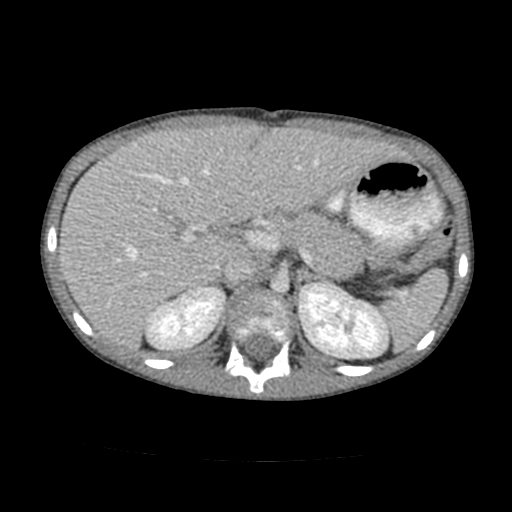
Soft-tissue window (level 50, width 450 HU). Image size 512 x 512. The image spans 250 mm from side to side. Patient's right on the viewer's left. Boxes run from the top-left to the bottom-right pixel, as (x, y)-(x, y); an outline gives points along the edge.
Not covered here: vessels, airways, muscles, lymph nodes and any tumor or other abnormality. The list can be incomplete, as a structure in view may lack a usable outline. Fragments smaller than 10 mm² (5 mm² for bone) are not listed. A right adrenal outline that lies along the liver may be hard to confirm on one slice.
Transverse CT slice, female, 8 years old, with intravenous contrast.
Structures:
- Vertebral canal: outline (255, 335) (267, 335) (270, 336) (273, 340) (273, 349) (270, 355) (265, 359) (258, 360) (249, 356) (243, 347) (245, 341) (248, 338)
- Liver: outline (233, 124) (366, 139) (391, 146) (409, 157) (376, 162) (309, 205) (235, 219) (214, 227) (209, 233) (226, 241) (229, 250) (221, 277) (217, 281) (173, 292) (162, 299) (143, 326) (136, 347) (114, 343) (85, 316) (62, 273) (60, 232) (76, 184) (94, 164) (151, 132)
- Spleen: outline (435, 267) (442, 268) (447, 275) (447, 288) (441, 304) (421, 335) (395, 353) (391, 329) (380, 305) (404, 293) (426, 272)
- Stomach: outline (394, 160) (422, 166) (442, 191) (446, 211) (439, 227) (419, 245) (382, 266) (373, 267) (361, 232) (319, 211) (317, 205) (373, 166)
- Pancreas: outline (298, 211) (316, 212) (353, 229) (360, 236) (365, 248) (362, 269) (345, 279) (330, 278) (316, 270) (313, 257) (307, 250) (288, 247) (278, 226) (269, 218)
- Large bowel: outline (451, 215) (453, 215) (456, 219) (456, 238) (453, 246) (444, 256) (426, 268) (412, 274) (398, 275) (385, 271) (386, 268) (392, 266) (424, 246) (437, 234)
- Left adrenal: (296, 262)-(318, 284)
- Right kidney: outline (199, 287) (217, 287) (225, 295) (223, 309) (210, 333) (196, 344) (182, 349) (161, 349) (150, 344) (144, 330) (157, 308) (167, 300)
- Left kidney: outline (316, 281) (331, 282) (354, 298) (379, 310) (389, 333) (384, 352) (374, 357) (349, 359) (329, 355) (312, 344) (300, 321) (298, 300) (300, 289)
- Bone: (47, 227)-(56, 251); (74, 312)-(91, 334); (145, 359)-(172, 369); outline (286, 342) (287, 364) (289, 366) (289, 373) (287, 375) (284, 374) (282, 376) (276, 376) (266, 379) (262, 385) (262, 391) (258, 393) (250, 389) (250, 382) (245, 376) (233, 375) (230, 370) (227, 369) (227, 364) (230, 358) (231, 351) (233, 348) (235, 348) (242, 357) (243, 365) (245, 367) (249, 367) (255, 374) (258, 375) (265, 368) (272, 366) (274, 358) (281, 351); (338, 365)-(371, 376); (417, 331)-(434, 349); (458, 254)-(467, 276)
- Body surface (skin): outline (214, 107) (294, 109) (362, 118) (409, 132) (429, 143) (444, 157) (467, 195) (473, 235) (473, 273) (459, 313) (429, 355) (399, 375) (361, 389) (317, 399) (261, 401) (191, 393) (141, 379) (101, 360) (76, 338) (50, 295) (40, 256) (43, 217) (60, 172) (83, 146) (124, 124) (170, 111)